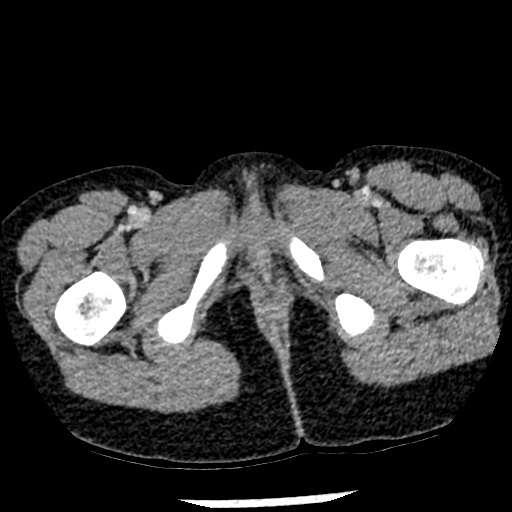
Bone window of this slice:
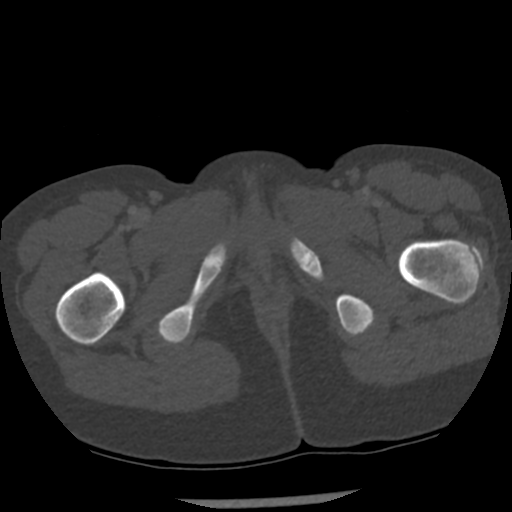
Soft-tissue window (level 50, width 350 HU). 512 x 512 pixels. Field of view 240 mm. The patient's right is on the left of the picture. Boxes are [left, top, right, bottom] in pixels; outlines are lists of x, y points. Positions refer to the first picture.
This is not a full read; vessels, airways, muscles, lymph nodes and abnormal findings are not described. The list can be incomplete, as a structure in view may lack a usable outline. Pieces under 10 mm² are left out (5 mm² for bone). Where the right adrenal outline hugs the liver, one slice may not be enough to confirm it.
CT, axial slice, female aged 7, IV contrast given.
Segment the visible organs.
- Right proximal femur: outline 98,271 107,275 119,287 125,301 125,308 104,335 94,343 87,345 72,340 63,332 56,321 55,308 67,289
- Left proximal femur: outline 450,238 474,246 483,261 476,290 462,303 450,301 408,283 401,276 398,268 399,256 409,244 416,241
- Other bones: outline 219,243 224,245 225,259 221,270 196,303 189,333 179,342 173,343 166,341 158,332 158,322 165,314 183,305 189,299 204,258 210,250; outline 293,238 297,238 300,240 318,257 322,269 322,279 319,280 301,269 290,250 290,244; [335, 293, 374, 335]
- Outer skin contour: outline 371,145 419,146 463,156 495,177 510,210 510,302 479,378 447,422 429,432 404,439 347,447 305,446 270,457 218,464 176,463 123,455 92,445 68,428 32,378 1,302 1,219 39,190 100,168 140,166 182,181 192,178 212,162 239,152 272,152 307,166 324,167 353,150